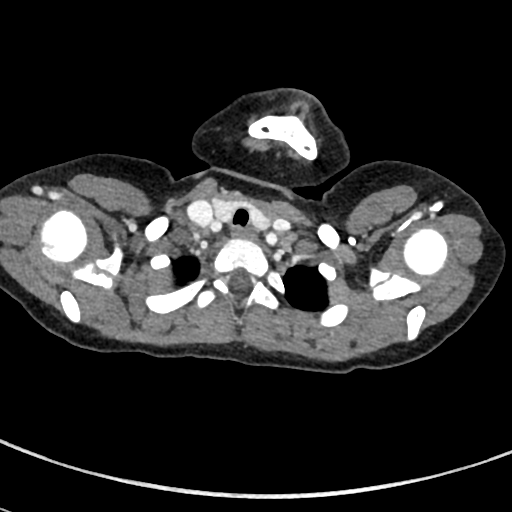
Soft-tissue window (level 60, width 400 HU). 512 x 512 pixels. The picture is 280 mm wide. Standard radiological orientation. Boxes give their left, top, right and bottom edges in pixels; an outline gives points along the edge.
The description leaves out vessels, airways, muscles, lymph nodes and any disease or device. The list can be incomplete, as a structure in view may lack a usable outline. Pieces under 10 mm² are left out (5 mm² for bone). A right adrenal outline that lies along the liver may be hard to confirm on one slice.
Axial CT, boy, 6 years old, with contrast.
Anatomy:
Right lung at left=174, top=258, right=197, bottom=279; 1.2 cm². Spinal canal at left=228, top=270, right=251, bottom=294. Left lung: left=282, top=264, right=329, bottom=312; 5.6 cm². The bones are at left=42, top=210, right=86, bottom=261; left=60, top=291, right=80, bottom=321; outline (88, 264) (93, 265) (92, 271) (94, 273) (102, 273) (107, 277) (111, 278) (111, 286) (105, 288) (103, 286) (95, 285) (74, 276) (74, 271) (83, 268); outline (116, 248) (118, 248) (121, 253) (121, 259) (117, 273) (114, 275) (106, 269) (100, 268) (96, 264) (96, 261) (99, 259) (103, 260) (110, 257); left=145, top=217, right=167, bottom=241; outline (201, 280) (203, 280) (204, 282) (193, 297) (181, 306) (171, 311) (159, 313) (150, 309) (146, 303) (146, 300) (149, 296) (171, 293); left=150, top=254, right=169, bottom=269; left=198, top=291, right=214, bottom=307; left=214, top=239, right=267, bottom=275; left=214, top=279, right=227, bottom=293; outline (266, 116) (296, 117) (314, 139) (316, 156) (313, 159) (308, 159) (300, 155) (283, 140) (256, 138) (250, 135) (248, 131) (249, 127) (254, 122); outline (258, 282) (260, 282) (277, 301) (277, 305) (274, 308) (258, 303) (253, 299) (248, 304) (248, 299) (255, 285); left=268, top=273, right=283, bottom=292; left=318, top=224, right=339, bottom=248; left=318, top=263, right=335, bottom=280; left=321, top=304, right=347, bottom=326; left=370, top=269, right=419, bottom=299; left=404, top=229, right=446, bottom=274; left=407, top=306, right=425, bottom=339. The skin surface is at outline (274, 87) (296, 88) (317, 99) (342, 132) (357, 162) (408, 162) (449, 179) (478, 203) (499, 234) (505, 259) (497, 281) (469, 319) (439, 346) (414, 361) (395, 367) (344, 373) (193, 357) (108, 353) (84, 349) (54, 335) (1, 292) (2, 184) (54, 164) (103, 153) (143, 158) (174, 173) (186, 174) (196, 167) (193, 137) (205, 120) (245, 94).